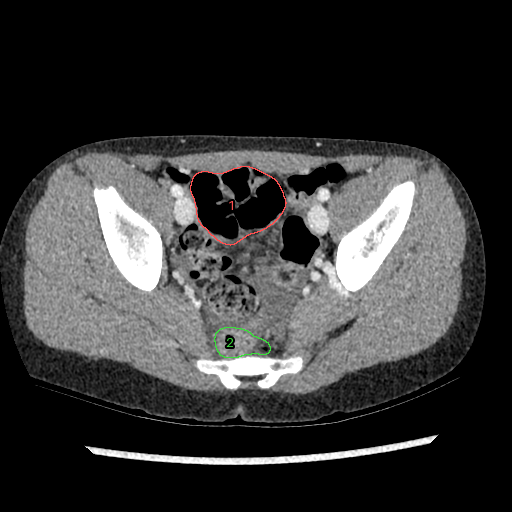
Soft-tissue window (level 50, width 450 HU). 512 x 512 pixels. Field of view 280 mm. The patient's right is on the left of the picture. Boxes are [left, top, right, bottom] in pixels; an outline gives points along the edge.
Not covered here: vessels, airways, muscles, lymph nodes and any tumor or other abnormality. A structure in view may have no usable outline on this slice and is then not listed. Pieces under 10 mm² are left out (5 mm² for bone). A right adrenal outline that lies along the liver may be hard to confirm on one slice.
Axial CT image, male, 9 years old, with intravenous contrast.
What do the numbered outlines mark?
1: small intestine
2: rectum
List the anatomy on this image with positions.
[{"structure": "large intestine", "location": ["outline 163,165 173,166 179,172 190,176 188,184 183,185 176,183 165,177 160,171", "outline 193,222 206,231 231,256 237,270 256,285 262,305 255,317 218,319 210,315 201,296 182,269 178,257 178,233 183,226", "outline 331,162 341,163 345,169 345,176 338,183 319,188 305,215 309,230 321,239 322,245 301,282 291,290 281,289 274,283 273,271 280,252 279,226 289,207 285,177 293,172 306,173 317,166"]},
{"structure": "small intestine", "location": ["outline 240,166 255,168 274,178 286,203 272,224 230,245 217,240 198,221 190,185 198,172 222,173"]},
{"structure": "rectum", "location": ["[214, 327, 270, 357]"]},
{"structure": "bones", "location": ["outline 110,186 128,207 155,228 161,239 162,269 158,282 150,291 140,289 123,276 106,246 93,191 95,188 106,189", "outline 247,356 270,358 274,360 287,360 300,357 302,363 298,371 295,373 282,374 272,385 265,388 258,385 258,382 266,377 267,375 265,373 252,375 234,374 233,376 240,384 235,388 228,388 216,374 208,374 201,371 197,366 199,360 211,360 215,362", "outline 407,181 413,183 414,194 410,213 401,234 371,278 355,291 347,289 335,266 341,239 365,221 395,186"]},
{"structure": "skin surface", "location": ["outline 170,135 372,140 419,148 441,160 460,181 471,201 485,256 481,318 475,337 461,361 441,379 398,399 359,411 293,423 205,422 159,417 94,399 35,377 20,354 1,298 1,229 16,202 46,165 74,148 115,138"]}]